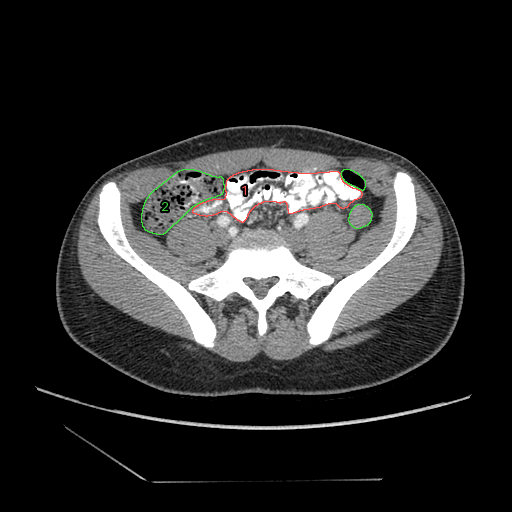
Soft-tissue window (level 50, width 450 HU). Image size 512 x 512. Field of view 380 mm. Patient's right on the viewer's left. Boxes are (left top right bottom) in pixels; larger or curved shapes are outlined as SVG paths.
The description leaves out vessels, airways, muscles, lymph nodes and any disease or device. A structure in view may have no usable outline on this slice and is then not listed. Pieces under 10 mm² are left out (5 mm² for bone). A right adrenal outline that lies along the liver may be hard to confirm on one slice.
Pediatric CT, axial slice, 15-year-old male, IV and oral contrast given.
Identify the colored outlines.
1: small intestine
2: large intestine
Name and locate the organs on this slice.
| Label | Position |
|---|---|
| Small intestine | outline M252 169L299 173L338 171L342 180L360 190L362 195L344 208L329 203L293 213H288L284 201H264L256 205L243 222L226 211L207 216L192 212L202 202L223 199L226 194V180L233 174Z |
| Large intestine | outline M182 169H194L212 176H221L224 184L222 194L193 206L163 234L145 230L141 222V213L146 198L154 189Z; (340 169 365 190); (348 204 372 228) |
| Skeleton | outline M110 182L115 184L120 194V217L130 247L148 265L175 280L197 302L215 327V337L211 347H207L194 338L187 320L173 300L120 256L104 237L98 223L99 195L103 187Z; outline M280 246L287 248L300 264L332 277L333 281L318 288L306 299L296 297L289 291L277 296L266 310L267 326L261 335L258 331V311L247 298L232 291L217 300L188 287L192 280L222 266L233 250L244 248L271 251Z with a hole M274 275L279 277V281L269 289L263 299H258L242 280L248 276L259 279Z; outline M399 172L410 177L414 188L416 220L409 239L392 258L350 296L334 322L329 336L318 344H311L307 325L318 306L338 282L371 263L389 243L395 229L397 203L394 181Z |
| Outer skin contour | outline M277 124L318 128L383 148L411 162L435 187L457 230L464 269L461 310L443 347L423 365L396 379L346 393L292 395L268 392L230 397H181L140 383L79 346L60 319L56 301V270L68 225L90 187L112 168L187 138L222 128Z |